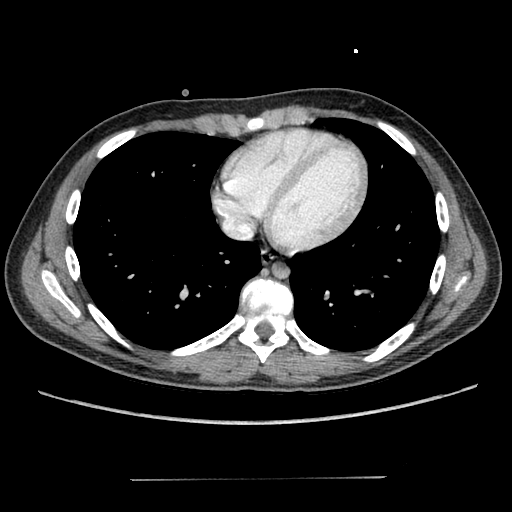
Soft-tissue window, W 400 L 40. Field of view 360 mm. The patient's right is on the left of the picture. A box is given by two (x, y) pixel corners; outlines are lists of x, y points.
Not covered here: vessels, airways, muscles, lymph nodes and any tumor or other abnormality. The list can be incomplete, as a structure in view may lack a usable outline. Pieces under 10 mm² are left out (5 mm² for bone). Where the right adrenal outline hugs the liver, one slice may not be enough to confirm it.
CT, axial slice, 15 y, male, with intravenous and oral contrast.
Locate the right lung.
Outline (155, 132) (203, 134) (238, 142) (213, 174) (209, 185) (210, 209) (215, 223) (227, 237) (238, 242) (251, 242) (258, 248) (261, 265) (241, 286) (235, 312) (226, 323) (190, 343) (171, 349) (141, 345) (116, 327) (84, 284) (74, 247) (74, 224) (86, 183) (94, 169) (117, 148) with a hole (184, 283) (190, 294) (181, 301) (177, 294).
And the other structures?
- Spinal canal: (254, 322)-(273, 338)
- Left lung: outline (322, 118) (355, 120) (382, 131) (413, 159) (433, 194) (439, 242) (425, 293) (398, 329) (364, 349) (345, 350) (323, 345) (300, 328) (294, 315) (290, 261) (305, 257) (343, 234) (360, 213) (368, 193) (368, 160) (362, 149) (348, 135) (319, 122) with a hole (354, 286) (368, 287) (374, 291) (374, 296) (355, 296) (352, 293) with a hole (326, 289) (330, 291) (332, 307) (321, 298)
- Heart: outline (290, 127) (323, 130) (352, 141) (366, 161) (367, 187) (359, 211) (345, 230) (320, 245) (288, 256) (276, 251) (259, 230) (248, 241) (227, 236) (214, 215) (211, 192) (220, 168) (236, 148) (261, 134)
- Esophagus: (261, 251)-(273, 265)
- Skeleton: outline (43, 271) (50, 272) (55, 277) (57, 283) (65, 296) (79, 311) (79, 315) (77, 317) (60, 300) (54, 297) (49, 292) (42, 279); (65, 190)-(79, 223); (65, 247)-(79, 279); outline (90, 304) (108, 320) (115, 330) (116, 334) (128, 346) (112, 337) (103, 329) (90, 313) (88, 307); outline (131, 130) (134, 133) (130, 138) (105, 155) (101, 157) (98, 155) (99, 149) (107, 141) (119, 134); outline (237, 315) (241, 316) (245, 320) (244, 323) (233, 331) (222, 342) (213, 345) (203, 351) (189, 355) (176, 355) (174, 353) (177, 349) (192, 344) (222, 328); outline (259, 279) (271, 280) (274, 283) (284, 285) (288, 289) (292, 297) (291, 308) (288, 313) (281, 312) (279, 315) (285, 323) (292, 320) (309, 339) (326, 348) (328, 350) (325, 353) (314, 354) (302, 348) (297, 339) (285, 328) (284, 333) (288, 337) (286, 342) (275, 347) (265, 361) (262, 362) (257, 354) (239, 339) (240, 334) (250, 320) (261, 316) (264, 317) (272, 308) (270, 304) (265, 302) (256, 307) (251, 305) (251, 292) (245, 297) (243, 296) (247, 286) with a hole (260, 321) (267, 321) (274, 328) (275, 331) (270, 337) (273, 343) (271, 346) (257, 346) (253, 343) (258, 337) (254, 329); (247, 118)-(263, 129); outline (410, 324) (413, 327) (411, 332) (397, 347) (374, 361) (369, 361) (365, 359) (366, 357) (371, 355) (384, 341) (402, 328); outline (379, 123) (390, 126) (403, 135) (412, 145) (415, 151) (414, 153) (409, 152) (393, 139) (379, 126); (430, 256)-(445, 292); (436, 193)-(449, 231); (456, 276)-(466, 290)
- Outer skin contour: outline (304, 88) (344, 88) (384, 100) (426, 128) (453, 159) (485, 213) (501, 260) (497, 299) (476, 328) (423, 363) (398, 375) (370, 385) (328, 393) (206, 393) (153, 385) (86, 363) (44, 342) (26, 328) (16, 315) (4, 286) (4, 260) (16, 229) (40, 185) (61, 156) (83, 134) (107, 118) (150, 102) (183, 97) (245, 98)